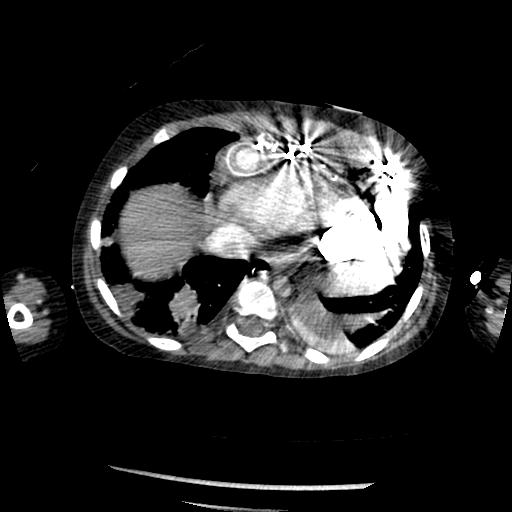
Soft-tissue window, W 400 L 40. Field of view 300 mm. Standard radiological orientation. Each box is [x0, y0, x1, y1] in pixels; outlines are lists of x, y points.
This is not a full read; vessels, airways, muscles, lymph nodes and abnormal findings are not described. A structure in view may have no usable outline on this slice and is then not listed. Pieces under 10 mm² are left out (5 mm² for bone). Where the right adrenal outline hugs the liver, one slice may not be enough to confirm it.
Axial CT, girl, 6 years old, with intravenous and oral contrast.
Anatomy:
| Structure | Location |
|---|---|
| Spinal canal | [240, 315, 262, 336] |
| Right lung | outline 193,127 216,127 237,135 234,141 216,155 206,192 194,195 176,183 135,190 127,198 117,226 110,229 108,206 129,169 154,146; outline 114,245 119,247 131,274 146,281 169,276 195,253 243,260 249,265 249,271 209,322 198,321 196,296 185,288 173,297 170,304 176,329 173,332 154,332 134,321 136,307 143,294 131,282 113,283 108,278 109,251 |
| Left lung | outline 413,231 418,234 423,257 423,267 417,286 397,321 371,342 360,344 354,340 354,333 373,322 376,316 373,313 336,313 326,306 326,302 332,298 368,296 392,284 401,271 403,260 410,249 410,233 |
| Heart | outline 291,166 313,166 339,174 356,184 376,205 391,244 393,267 390,281 360,292 329,292 287,261 261,248 230,208 227,195 |
| Esophagus | [247, 258, 273, 281] |
| Liver | outline 160,183 181,184 196,198 226,211 229,218 204,235 189,251 181,266 149,280 136,275 126,262 119,236 119,216 122,206 134,191 |
| Skeleton | [9, 303, 32, 328]; [90, 220, 100, 248]; outline 100,279 106,285 115,300 119,312 118,314 109,306 104,299 97,283; [111, 167, 126, 188]; [149, 338, 180, 350]; [154, 129, 167, 142]; outline 232,324 235,326 239,334 252,338 261,337 270,331 275,335 275,341 258,345 252,350 248,351 228,335 226,331 228,327; [238, 279, 275, 318]; [305, 348, 325, 363]; outline 385,338 387,338 388,340 379,351 362,360 357,360 360,354 368,346 378,340; [386, 151, 403, 174]; [404, 287, 422, 320]; [420, 225, 429, 255] |
| Outer skin contour | outline 194,98 278,100 300,105 349,108 392,128 421,155 431,171 451,227 451,286 435,328 416,349 388,365 355,375 312,379 274,377 128,355 106,344 75,313 69,318 58,345 50,353 39,359 29,359 20,352 1,301 1,277 17,268 29,267 65,284 71,275 76,217 88,185 108,149 141,114 169,102; [466, 260, 510, 343] |